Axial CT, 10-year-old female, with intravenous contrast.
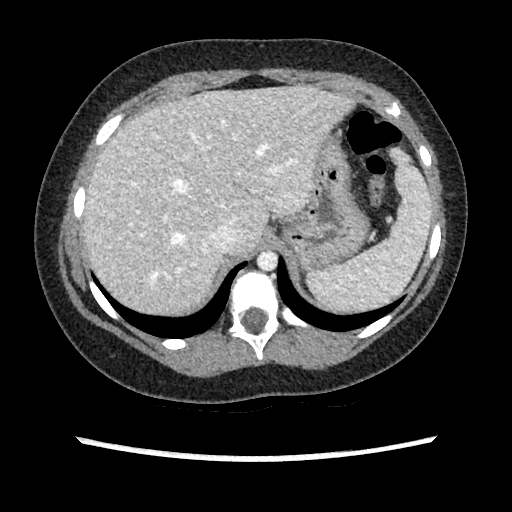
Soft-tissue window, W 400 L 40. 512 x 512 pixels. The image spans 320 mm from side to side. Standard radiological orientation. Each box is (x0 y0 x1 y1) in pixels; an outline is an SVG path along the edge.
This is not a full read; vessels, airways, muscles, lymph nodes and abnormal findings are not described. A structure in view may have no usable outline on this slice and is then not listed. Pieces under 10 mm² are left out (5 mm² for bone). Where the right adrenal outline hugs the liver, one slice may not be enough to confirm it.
Structures:
- Liver: outline M292 85L318 88L355 101L354 107L334 124L323 142L304 207L290 215H274L268 220L254 248L226 257L215 273L206 298L192 313H142L114 298L88 263L82 222L90 176L100 152L116 130L146 108L198 92Z
- Right lung: outline M234 269H236V272L229 285L227 300L218 317L204 331L194 333L187 337H161L159 335H153L126 320L110 301L111 298L124 308L144 316L186 318L203 310L210 303L226 277Z
- Vertebral canal: (241 307 267 331)
- Left lung: outline M280 261L285 267L287 277L293 289L308 304L322 312L335 316H353L379 310L391 304L394 306L390 311L374 321L353 329L333 331L313 325L299 317L284 302L278 289V265Z
- Stomach: outline M330 134L338 139L346 155L351 194L367 216L370 229L366 242L354 255L330 266L305 270L294 251L284 242L281 227L285 218L300 213L306 207L316 165Z
- Spleen: outline M393 147L402 148L411 155L429 192L431 217L421 258L407 284L381 305L358 311L330 309L314 298L305 276L308 272L339 264L387 236L396 221L401 200L390 156Z
- Large bowel: outline M361 108L388 120L397 126L405 136L403 143L391 145L381 151L389 169L385 177L383 205L380 209H373L368 205L366 191L368 176L344 137L347 119L354 111Z
- Bone: (73 188 85 216); outline M91 282L97 287L107 300L116 315L115 317H112L108 314L98 303L90 288Z; outline M116 116L121 117L117 127L103 143L98 144L96 142L98 132L106 122Z; (163 339 185 349); outline M250 272L263 274L270 280L277 303L275 317L278 325L261 349L262 357L260 359L256 355L253 347L246 340L233 335L234 332L230 331L234 324L233 289L238 279Z with a hole M251 305L264 309L269 316L265 331L256 336L244 330L237 315Z; (283 309 305 326); outline M386 316H389L390 318L383 327L368 336H359L368 326Z; (386 102 399 116); (419 146 431 165); (429 225 440 257)
- Body surface (skin): outline M210 38H320L372 50L395 63L415 81L453 141L463 169L467 195V226L457 274L445 304L427 334L404 357L368 379L315 395H276L231 403H179L156 399L131 391L98 370L68 339L50 309L36 266L34 220L43 177L64 130L89 94L124 62L166 44Z